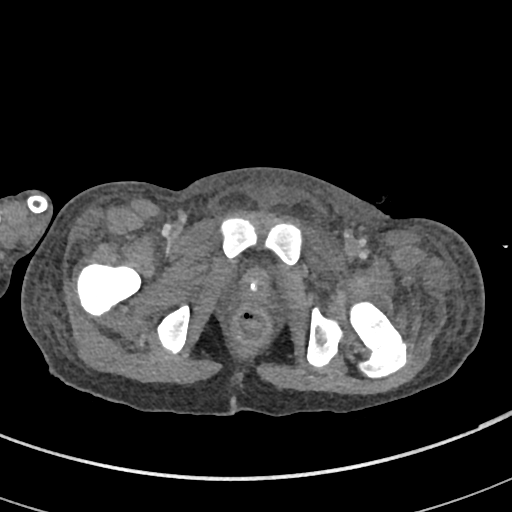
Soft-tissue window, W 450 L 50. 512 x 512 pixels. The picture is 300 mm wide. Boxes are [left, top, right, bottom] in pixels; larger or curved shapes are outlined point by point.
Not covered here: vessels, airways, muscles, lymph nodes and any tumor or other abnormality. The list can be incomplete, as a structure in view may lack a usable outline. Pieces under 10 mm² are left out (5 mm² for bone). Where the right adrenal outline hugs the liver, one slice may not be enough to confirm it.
Pediatric CT, axial slice, 10 y, girl, contrast given.
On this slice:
[{"structure": "rectum", "location": ["outline 243,303 261,304 273,316 273,334 269,341 259,348 252,349 241,347 237,345 231,337 231,320 238,306"], "area": "5.8 cm²"},
{"structure": "right proximal femur", "location": ["outline 89,263 111,266 124,265 133,268 140,276 141,287 135,294 121,301 102,315 96,317 90,315 83,309 80,303 76,284 78,272"], "area": "8.9 cm²"},
{"structure": "left proximal femur", "location": ["outline 359,301 368,301 377,306 407,345 406,364 387,377 369,378 358,367 358,362 367,360 371,354 350,323 350,308"], "area": "10.3 cm²"},
{"structure": "other bones", "location": ["[27, 196, 47, 212]", "outline 185,305 189,309 189,319 186,331 186,338 182,347 177,352 174,353 162,344 157,329 165,317", "outline 234,218 248,221 254,229 256,240 255,243 247,246 236,255 229,258 225,254 223,249 224,234 222,231 222,224 226,220", "outline 278,224 289,224 299,230 301,239 299,256 295,263 293,264 286,263 271,248 266,245 266,239 268,237 268,234 271,229", "outline 314,308 317,308 324,318 334,321 341,331 341,336 337,343 337,351 329,361 322,366 315,366 311,364 307,359 311,315"]},
{"structure": "skin surface", "location": ["outline 246,167 284,168 314,176 377,204 393,216 439,222 466,242 481,272 485,306 479,339 453,375 404,399 349,413 309,411 267,415 245,412 221,416 141,411 84,393 50,373 24,323 17,285 14,283 1,293 1,197 32,190 44,194 56,204 63,204 89,188 109,182 138,181 181,188 211,174"]}]